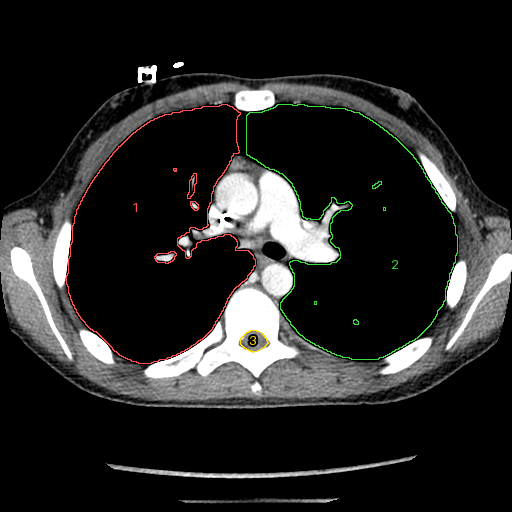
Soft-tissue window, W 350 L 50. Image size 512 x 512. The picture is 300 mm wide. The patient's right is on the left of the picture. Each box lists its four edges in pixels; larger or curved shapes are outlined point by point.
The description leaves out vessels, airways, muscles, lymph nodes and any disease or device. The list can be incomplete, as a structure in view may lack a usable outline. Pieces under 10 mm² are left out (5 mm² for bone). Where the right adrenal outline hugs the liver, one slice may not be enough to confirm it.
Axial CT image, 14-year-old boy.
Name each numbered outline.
1: right lung
2: left lung
3: spinal canal
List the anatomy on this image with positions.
| Organ or tissue | Where |
|---|---|
| Spinal canal | left=240, top=330, right=268, bottom=352 |
| Right lung | outline (221, 104) (240, 112) (236, 120) (239, 152) (233, 154) (213, 187) (207, 209) (208, 225) (202, 229) (191, 227) (177, 239) (177, 244) (188, 258) (197, 242) (230, 234) (237, 241) (235, 249) (248, 250) (255, 259) (255, 265) (247, 278) (233, 290) (212, 329) (202, 339) (166, 359) (151, 363) (131, 361) (114, 351) (85, 324) (70, 299) (66, 275) (76, 209) (104, 163) (141, 126) (164, 114) with a hole (194, 173) (194, 191) (188, 198) (189, 181) with a hole (171, 251) (176, 254) (167, 263) (158, 262) (154, 257); 111.8 cm² |
| Left lung | outline (277, 104) (345, 108) (369, 118) (413, 155) (451, 213) (457, 235) (457, 253) (445, 289) (445, 300) (431, 324) (417, 338) (383, 357) (351, 359) (331, 353) (300, 335) (280, 309) (280, 302) (294, 285) (290, 261) (329, 264) (340, 257) (339, 249) (330, 242) (330, 223) (337, 212) (352, 205) (348, 201) (337, 203) (332, 197) (319, 219) (306, 219) (302, 216) (292, 184) (281, 173) (246, 154) (246, 115); 117.9 cm² |
| Esophagus | left=259, top=256, right=270, bottom=267 |
| Bones | outline (15, 247) (21, 248) (30, 257) (34, 277) (46, 301) (54, 325) (71, 354) (70, 357) (66, 354) (59, 340) (53, 332) (37, 294) (25, 280) (15, 274) (11, 265) (11, 251); left=53, top=224, right=70, bottom=285; outline (82, 331) (87, 331) (96, 335) (107, 345) (112, 359) (110, 363) (106, 363) (98, 359) (87, 349) (80, 335); outline (248, 288) (264, 294) (275, 306) (278, 313) (277, 340) (294, 351) (291, 357) (273, 361) (257, 376) (236, 361) (224, 362) (204, 376) (198, 371) (197, 363) (176, 376) (152, 377) (146, 373) (151, 365) (194, 347) (218, 323) (221, 337) (204, 348) (199, 360) (221, 345) (227, 336) (226, 309) (237, 292) with a hole (251, 329) (261, 332) (271, 344) (258, 351) (240, 347) (238, 341); left=236, top=90, right=273, bottom=110; left=252, top=383, right=260, bottom=391; outline (426, 338) (430, 341) (430, 344) (428, 348) (416, 360) (398, 371) (390, 373) (383, 372) (383, 370) (391, 364) (391, 362) (388, 359) (391, 355) (418, 340); outline (422, 156) (424, 156) (438, 170) (449, 184) (455, 196) (455, 206) (452, 209) (444, 201) (430, 179) (422, 162); outline (507, 253) (510, 254) (511, 260) (510, 270) (507, 277) (500, 282) (494, 284) (482, 296) (463, 330) (454, 342) (448, 347) (447, 346) (450, 340) (461, 326) (468, 310) (486, 282) (491, 267) (502, 254); left=447, top=262, right=466, bottom=306 |
| Skin surface | outline (181, 71) (251, 78) (338, 74) (392, 86) (412, 96) (447, 136) (479, 187) (510, 215) (510, 299) (493, 344) (436, 386) (404, 400) (370, 405) (259, 409) (148, 407) (111, 401) (78, 388) (41, 360) (12, 329) (1, 299) (1, 214) (47, 177) (80, 128) (106, 100) (138, 80) (156, 86) (165, 82) (172, 73) |